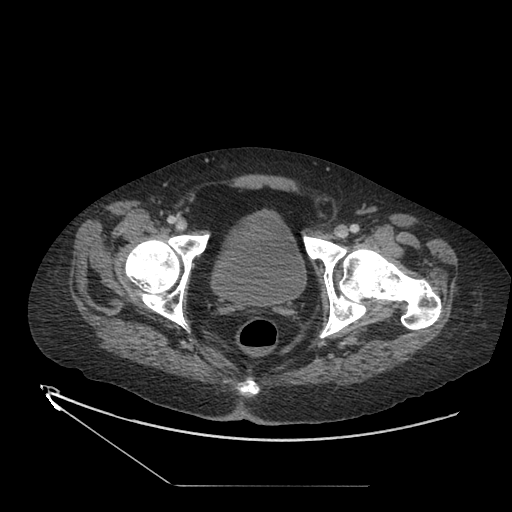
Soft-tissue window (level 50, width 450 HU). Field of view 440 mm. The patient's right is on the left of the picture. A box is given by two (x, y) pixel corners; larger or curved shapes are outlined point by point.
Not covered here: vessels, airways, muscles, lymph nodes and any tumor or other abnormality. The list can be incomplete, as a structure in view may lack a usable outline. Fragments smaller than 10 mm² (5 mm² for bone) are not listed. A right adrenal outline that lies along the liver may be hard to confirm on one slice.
CT, axial slice, 16 y, boy, IV and oral contrast given.
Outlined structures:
| Organ or tissue | Where |
|---|---|
| Urinary bladder | outline (264, 208) (281, 214) (299, 248) (307, 273) (304, 290) (289, 301) (267, 304) (237, 302) (217, 295) (210, 286) (210, 275) (226, 238) (240, 220) |
| Rectum | (235, 316)-(278, 357) |
| Right femoral head | (126, 240)-(179, 292) |
| Left femoral head | outline (361, 249) (372, 250) (404, 275) (425, 281) (440, 300) (441, 307) (437, 319) (425, 327) (410, 329) (400, 321) (406, 311) (402, 301) (381, 298) (355, 301) (348, 297) (340, 286) (341, 265) (350, 253) |
| Other bones | outline (204, 234) (208, 234) (205, 247) (201, 253) (192, 259) (192, 266) (184, 288) (182, 314) (187, 324) (187, 328) (185, 328) (149, 308) (142, 300) (140, 293) (158, 293) (163, 291) (168, 294) (172, 293) (179, 285) (184, 273) (184, 262) (182, 256) (173, 247) (164, 242) (178, 235); (239, 380)-(259, 394); outline (304, 236) (319, 237) (346, 249) (345, 254) (333, 266) (331, 276) (333, 290) (338, 297) (344, 294) (351, 300) (360, 302) (365, 307) (365, 313) (355, 322) (348, 324) (338, 332) (324, 337) (320, 337) (320, 334) (327, 323) (330, 311) (329, 298) (323, 278) (325, 266) (319, 258) (312, 259) (308, 255) (303, 239) |
| Skin surface | outline (244, 146) (299, 152) (338, 164) (459, 224) (484, 242) (510, 275) (503, 319) (489, 358) (481, 366) (436, 389) (377, 413) (336, 423) (268, 427) (249, 421) (211, 421) (167, 409) (115, 385) (90, 379) (42, 353) (28, 326) (28, 296) (40, 262) (64, 227) (94, 201) (128, 182) (194, 154) |